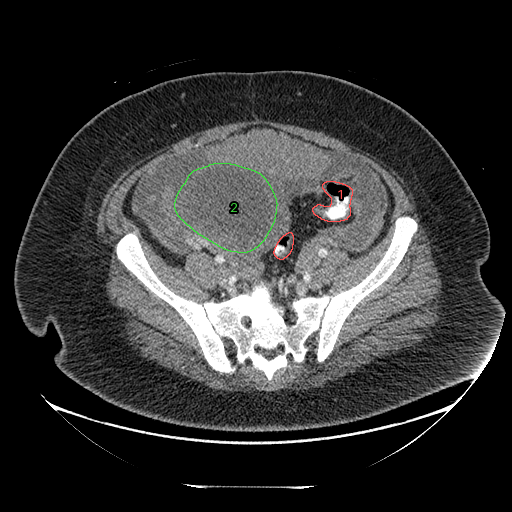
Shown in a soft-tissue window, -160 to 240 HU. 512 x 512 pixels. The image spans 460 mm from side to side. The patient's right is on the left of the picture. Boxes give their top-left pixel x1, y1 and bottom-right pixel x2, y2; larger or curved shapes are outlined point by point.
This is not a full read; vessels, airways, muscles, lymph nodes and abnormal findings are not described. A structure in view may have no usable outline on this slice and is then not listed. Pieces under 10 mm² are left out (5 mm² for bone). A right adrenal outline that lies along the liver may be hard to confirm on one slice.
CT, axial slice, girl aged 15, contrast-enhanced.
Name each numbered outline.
1: large bowel
2: bladder
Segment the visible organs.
- Large bowel: outline [288, 232, 291, 232, 293, 235, 292, 249, 286, 257, 283, 259, 279, 259, 274, 255, 273, 251, 279, 239]; outline [326, 181, 339, 182, 349, 186, 352, 189, 352, 195, 349, 205, 350, 215, 347, 219, 340, 221, 327, 221, 321, 219, 313, 213, 312, 208, 317, 204, 329, 206, 331, 203, 331, 198, 322, 188, 322, 184]
- Bladder: outline [213, 163, 230, 163, 254, 170, 266, 179, 274, 193, 277, 203, 274, 222, 264, 240, 250, 251, 230, 251, 218, 246, 194, 231, 175, 211, 176, 195, 188, 175]
- Bone: outline [399, 218, 410, 218, 417, 225, 402, 259, 388, 278, 352, 309, 332, 350, 323, 360, 319, 361, 317, 354, 319, 327, 302, 344, 306, 351, 301, 361, 295, 360, 291, 352, 285, 353, 286, 347, 281, 342, 269, 348, 258, 343, 254, 345, 254, 352, 268, 361, 279, 355, 285, 356, 286, 365, 278, 368, 271, 379, 254, 365, 249, 356, 239, 361, 234, 340, 219, 333, 225, 356, 233, 370, 215, 369, 184, 318, 140, 280, 119, 258, 116, 250, 122, 238, 128, 234, 135, 235, 157, 278, 177, 296, 203, 307, 206, 303, 219, 304, 239, 295, 250, 296, 257, 287, 263, 287, 268, 292, 269, 302, 289, 329, 297, 323, 298, 314, 293, 306, 296, 301, 333, 297, 359, 284, 371, 273, 387, 251] with a hole [243, 315, 251, 318, 250, 329, 240, 323]
- Body surface (skin): outline [271, 70, 301, 70, 306, 72, 315, 72, 319, 74, 325, 74, 329, 76, 334, 76, 337, 78, 348, 80, 355, 84, 363, 86, 365, 88, 367, 88, 369, 90, 371, 90, 373, 92, 375, 92, 377, 94, 379, 94, 381, 96, 383, 96, 385, 98, 392, 101, 407, 111, 425, 126, 443, 146, 472, 190, 480, 204, 488, 224, 490, 249, 487, 259, 482, 267, 481, 273, 482, 274, 482, 278, 485, 284, 502, 305, 504, 313, 502, 324, 494, 347, 494, 350, 492, 352, 488, 362, 482, 370, 481, 373, 468, 385, 463, 387, 455, 387, 446, 391, 443, 391, 441, 393, 437, 393, 435, 395, 431, 395, 429, 397, 421, 399, 419, 401, 407, 405, 405, 407, 402, 407, 395, 411, 375, 419, 366, 421, 358, 425, 353, 425, 351, 427, 345, 427, 341, 429, 333, 429, 330, 431, 323, 431, 319, 433, 307, 433, 302, 435, 280, 435, 279, 436, 276, 436, 284, 435, 285, 434, 284, 433, 265, 433, 264, 434, 229, 433, 228, 434, 237, 437, 238, 436, 268, 436, 268, 437, 235, 437, 230, 435, 217, 435, 212, 433, 200, 433, 197, 431, 187, 431, 185, 429, 179, 429, 176, 427, 171, 427, 161, 423, 157, 423, 155, 421, 151, 421, 149, 419, 145, 419, 142, 417, 139, 417, 137, 415, 134, 415, 119, 409, 117, 407, 114, 407, 85, 390, 66, 376, 60, 370, 56, 363, 56, 354, 59, 348, 58, 336, 51, 330, 47, 331, 41, 335, 33, 333, 25, 325, 19, 312, 19, 309, 17, 306, 17, 301, 15, 297, 15, 286, 14, 285, 15, 261, 19, 245, 23, 236, 23, 233, 27, 224, 27, 221, 29, 218, 29, 215, 35, 200, 37, 198, 37, 196, 40, 191, 40, 189, 58, 155, 70, 139, 96, 114, 118, 100, 136, 92, 139, 92, 146, 88, 149, 88, 151, 86, 153, 86, 158, 83, 167, 80, 171, 80, 174, 78, 179, 78, 183, 76, 189, 76, 193, 74, 201, 74, 206, 72, 264, 72]